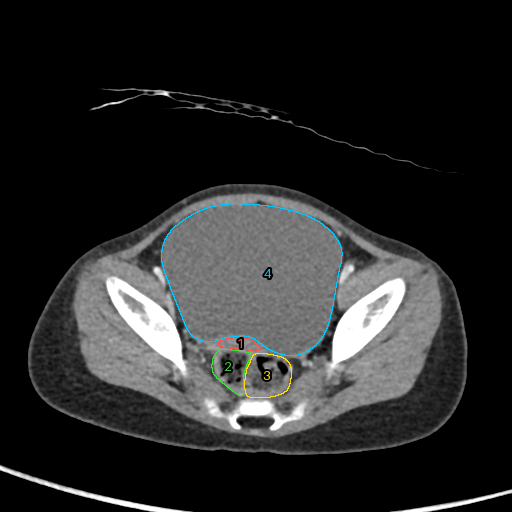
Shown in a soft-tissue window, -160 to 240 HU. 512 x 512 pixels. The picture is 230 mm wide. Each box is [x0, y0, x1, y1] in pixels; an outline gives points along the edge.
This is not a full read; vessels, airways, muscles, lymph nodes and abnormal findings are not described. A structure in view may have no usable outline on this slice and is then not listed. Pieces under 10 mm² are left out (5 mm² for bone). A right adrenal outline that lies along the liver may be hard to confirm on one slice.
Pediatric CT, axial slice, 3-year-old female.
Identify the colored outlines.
1: uterus and cervix
2: large intestine
3: rectum
4: urinary bladder
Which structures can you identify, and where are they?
Urinary bladder: outline 230,203 275,206 305,214 322,223 338,240 342,255 329,322 321,339 309,350 297,355 284,355 248,336 202,341 187,330 162,266 164,239 175,225 191,214 210,206. Large intestine: outline 219,349 231,349 251,353 243,375 242,395 238,395 232,391 213,374 211,367 212,358. Uterus and cervix at [218, 337, 260, 351]. Rectum at outline 255,353 267,353 281,356 289,362 291,367 291,378 286,391 270,397 249,397 246,395 244,389 246,368 252,355. Skeleton at outline 111,278 125,282 157,304 170,317 179,337 183,369 156,351 123,318 108,292 107,282; [208, 403, 216, 413]; outline 244,402 267,402 270,404 273,412 285,420 281,425 275,429 272,427 274,423 274,417 270,414 251,415 239,413 235,418 237,425 235,427 230,422 230,417 238,412 240,406; [291, 407, 301, 418]; outline 395,279 402,282 403,295 392,316 359,350 333,364 334,333 343,315 363,297 386,282. The outer skin contour is at outline 234,183 282,186 313,196 364,226 417,249 444,271 461,307 467,367 461,397 439,428 404,445 355,453 276,455 209,451 165,445 96,427 58,411 40,396 28,369 30,339 46,302 74,262 95,246 142,225 191,194.